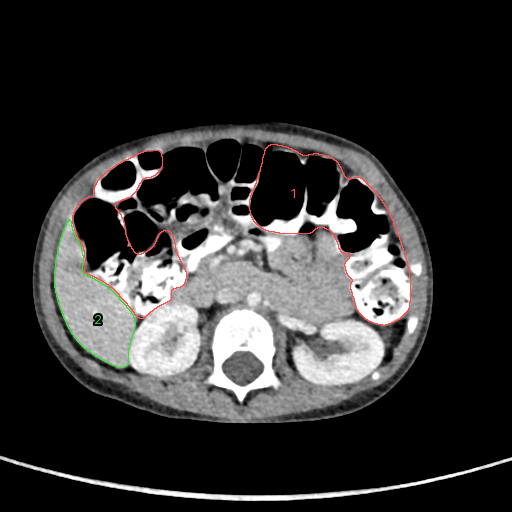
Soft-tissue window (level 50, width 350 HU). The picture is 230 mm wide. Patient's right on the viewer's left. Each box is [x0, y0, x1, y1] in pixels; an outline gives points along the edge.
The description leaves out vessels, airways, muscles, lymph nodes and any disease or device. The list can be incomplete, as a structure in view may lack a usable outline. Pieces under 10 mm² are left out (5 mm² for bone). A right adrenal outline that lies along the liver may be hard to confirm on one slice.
Transverse CT slice, 2-year-old boy, with contrast.
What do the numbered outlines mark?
1: large bowel
2: liver
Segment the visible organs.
| Label | Position |
|---|---|
| Liver | outline 68,219 81,246 82,272 111,289 133,314 135,326 128,349 128,363 123,367 112,365 84,348 73,336 62,315 54,287 54,270 60,238 |
| Large bowel | outline 146,150 161,152 161,169 144,178 136,191 115,207 123,218 127,239 138,254 148,250 161,231 171,232 186,279 182,286 171,291 169,301 139,318 111,287 84,272 84,251 74,230 72,215 84,198 93,195 97,180 107,170; outline 270,144 286,146 303,155 318,153 329,156 338,162 347,178 362,178 380,197 395,225 410,277 409,308 399,319 382,325 368,321 358,312 350,289 352,280 344,266 350,255 340,251 328,229 318,227 310,233 279,233 265,230 253,221 249,199 264,150 |
| Small bowel | outline 226,135 253,140 263,146 247,204 249,217 260,229 280,235 313,234 319,229 331,234 337,249 345,256 341,264 349,280 352,315 315,324 278,311 257,291 242,299 229,286 219,290 206,306 175,300 173,291 186,284 188,270 179,255 174,233 162,228 148,248 140,252 134,249 124,215 116,205 131,198 145,179 161,172 164,167 163,150 167,146 185,143 203,146 |
| Right kidney | outline 174,302 189,304 197,312 200,345 193,363 181,373 167,376 151,375 135,370 131,365 129,353 136,331 152,312 |
| Vertebral canal | [222, 352, 263, 386] |
| Left kidney | outline 348,319 365,323 381,337 383,354 379,364 371,373 351,383 325,385 304,379 296,368 293,348 295,346 303,348 317,360 333,360 341,356 346,351 346,343 343,340 325,339 321,334 321,328 335,321 |
| Bone | outline 236,310 250,310 262,317 269,325 273,342 271,368 276,379 274,385 250,389 241,398 231,389 221,387 210,379 214,370 213,342 216,329 225,316 with a hole 239,349 251,351 264,364 262,373 246,386 238,386 233,383 221,369 223,361; [408, 318, 416, 330] |
| Body surface (skin) | outline 231,121 296,124 334,134 361,146 386,169 421,224 433,278 427,333 415,360 402,378 385,394 361,409 326,419 281,423 224,423 164,417 105,397 84,386 61,364 42,333 33,300 34,251 43,220 70,178 95,157 125,142 190,124 |